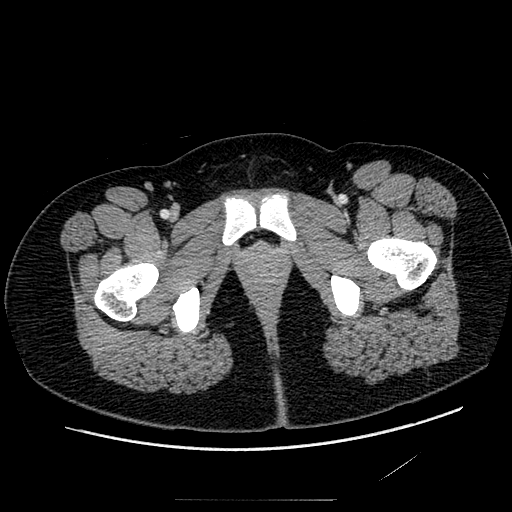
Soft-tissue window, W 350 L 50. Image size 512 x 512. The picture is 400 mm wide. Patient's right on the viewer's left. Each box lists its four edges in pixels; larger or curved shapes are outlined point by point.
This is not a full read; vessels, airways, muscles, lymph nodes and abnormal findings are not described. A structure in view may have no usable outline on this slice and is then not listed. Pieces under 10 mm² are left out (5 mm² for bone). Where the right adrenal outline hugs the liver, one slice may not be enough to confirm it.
Transverse CT slice, girl aged 16, IV and oral contrast given.
Structures:
The rectum is at outline (259, 275) (269, 278) (272, 282) (272, 288) (267, 295) (255, 295) (250, 291) (252, 278). Upper right femur at outline (145, 263) (152, 264) (157, 269) (158, 277) (153, 286) (134, 302) (136, 313) (132, 318) (126, 321) (115, 319) (96, 305) (94, 297) (100, 282) (122, 268). The upper left femur is at outline (386, 239) (400, 239) (423, 243) (433, 252) (436, 260) (435, 264) (422, 283) (412, 289) (406, 289) (398, 283) (395, 273) (380, 269) (371, 263) (368, 258) (370, 246) (378, 240). Remaining bones: outline (193, 287) (196, 288) (199, 293) (199, 317) (195, 327) (187, 332) (184, 332) (177, 325) (173, 306) (181, 294) (189, 291); outline (228, 198) (240, 199) (246, 201) (251, 205) (255, 214) (255, 227) (244, 232) (232, 243) (227, 245) (222, 241) (222, 237) (227, 223) (227, 211) (225, 202); outline (276, 194) (281, 197) (284, 197) (286, 200) (285, 206) (288, 217) (296, 233) (296, 238) (294, 240) (286, 239) (273, 230) (260, 225) (260, 208) (263, 203) (262, 200) (264, 198) (269, 199); outline (333, 275) (349, 279) (359, 288) (360, 293) (358, 299) (358, 308) (351, 315) (342, 313) (335, 303) (330, 283). Body surface (skin) at outline (264, 132) (292, 134) (326, 148) (354, 142) (412, 146) (452, 162) (482, 186) (511, 240) (509, 296) (497, 338) (484, 367) (429, 397) (361, 421) (317, 429) (273, 429) (247, 434) (196, 433) (138, 425) (75, 405) (36, 383) (14, 338) (4, 290) (16, 249) (41, 211) (66, 189) (94, 176) (134, 166) (165, 164) (220, 138).